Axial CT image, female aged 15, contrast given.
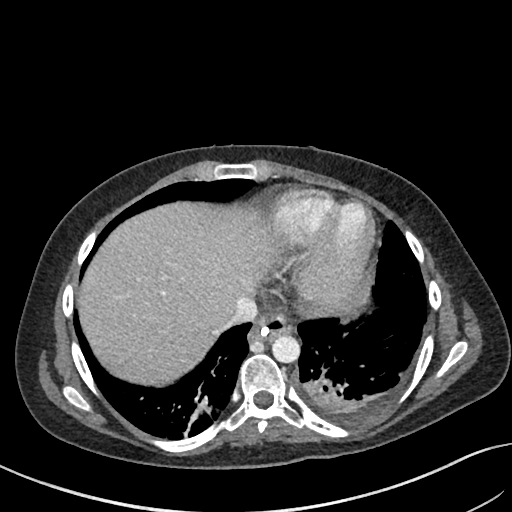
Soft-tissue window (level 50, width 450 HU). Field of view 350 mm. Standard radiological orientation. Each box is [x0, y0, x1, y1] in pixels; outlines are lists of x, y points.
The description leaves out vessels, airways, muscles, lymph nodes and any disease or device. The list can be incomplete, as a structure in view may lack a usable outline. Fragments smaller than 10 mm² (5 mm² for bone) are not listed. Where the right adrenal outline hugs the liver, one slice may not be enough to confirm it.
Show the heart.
Outline 281,186 311,186 364,202 375,214 379,228 377,253 370,269 363,274 343,257 316,246 310,246 301,256 288,256 276,229 261,208 265,195.
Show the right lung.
Outline 76,320 99,363 113,376 133,384 162,387 173,383 203,359 223,332 244,323 250,325 248,352 227,405 210,425 194,435 186,431 179,439 167,439 130,423 102,395 80,347; outline 232,178 251,180 254,185 246,194 229,202 177,200 142,211 117,225 93,252 96,240 102,230 122,211 148,194 176,182.
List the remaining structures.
Spinal canal: [253, 390, 273, 408]
Left lung: outline 388,220 400,229 419,264 426,288 427,320 413,359 399,381 384,391 360,399 348,399 340,384 334,384 323,375 305,382 300,380 298,325 315,319 332,319 345,325 369,309 382,228
Esophagus: [254, 313, 290, 342]
Liver: outline 173,202 252,206 271,224 279,241 280,253 256,290 238,299 230,317 216,331 209,348 190,369 161,385 127,381 112,375 95,355 80,322 78,290 101,246 116,227 148,210; outline 310,248 333,254 359,272 368,288 364,300 356,308 338,314 314,315 302,307 296,295 294,280 296,270
Skeleton: [62, 285, 73, 316]; outline 66,387 73,388 85,401 89,408 84,409 72,403 64,394 64,389; outline 73,343 75,343 78,346 85,360 91,375 95,392 87,385 76,367 72,356; outline 92,233 95,235 93,244 81,263 78,263 78,254 80,248 86,238; outline 258,354 270,358 281,372 285,387 283,399 293,411 303,416 303,409 289,397 291,387 319,418 347,434 337,437 325,435 305,424 298,427 277,415 264,420 267,425 261,432 258,423 263,419 252,415 232,430 221,428 211,439 192,449 174,452 154,442 191,438 224,422 243,403 245,395 242,389 241,369 248,359 with a hole 260,389 266,389 274,396 274,402 265,410 253,403 253,395; [214, 164, 256, 178]; outline 429,336 431,337 433,343 433,348 429,362 417,383 406,397 401,401 401,398 412,383 420,353 424,342; outline 406,232 409,232 419,242 423,252 422,261 418,259 412,250 406,237; [429, 281, 441, 308]; outline 458,342 466,343 467,345 464,353 458,360 453,363 441,375 438,376 437,373 450,354 451,349
Outer skin contour: outline 234,144 309,146 344,154 390,170 427,195 444,215 482,275 510,331 510,369 501,382 487,395 451,415 384,445 328,459 310,459 257,469 173,469 142,465 92,453 48,432 31,414 22,397 16,376 15,349 34,272 51,234 79,200 131,166 180,150